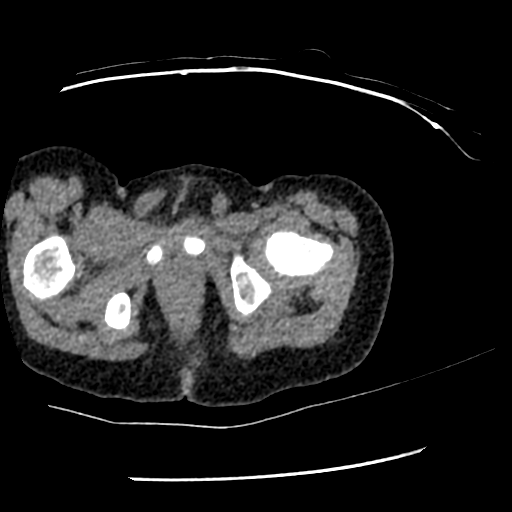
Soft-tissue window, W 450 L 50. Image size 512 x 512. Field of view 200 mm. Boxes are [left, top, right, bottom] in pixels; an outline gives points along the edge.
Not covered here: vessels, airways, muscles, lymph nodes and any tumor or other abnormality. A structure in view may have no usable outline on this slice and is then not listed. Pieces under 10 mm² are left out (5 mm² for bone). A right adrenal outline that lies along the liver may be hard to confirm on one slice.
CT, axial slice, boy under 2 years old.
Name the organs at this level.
Rectum, prostate gland, gonads, upper right femur and upper left femur.
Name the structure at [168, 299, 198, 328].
Rectum.
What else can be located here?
- Prostate gland: [162, 263, 194, 296]
- Gonads: [134, 190, 166, 217]; [212, 192, 226, 214]
- Upper right femur: [24, 237, 74, 298]
- Upper left femur: [266, 231, 332, 276]
- Remaining bones: [104, 292, 130, 329]; [147, 245, 162, 263]; [184, 237, 204, 254]; [230, 256, 270, 315]
- Body surface (skin): outline 50,146 69,146 94,156 123,185 160,170 190,164 215,166 255,180 315,173 335,174 352,180 379,205 393,246 389,297 371,348 359,363 342,375 235,407 108,399 67,387 38,372 22,355 8,318 1,309 5,304 0,271 5,206 1,202 22,161 33,152